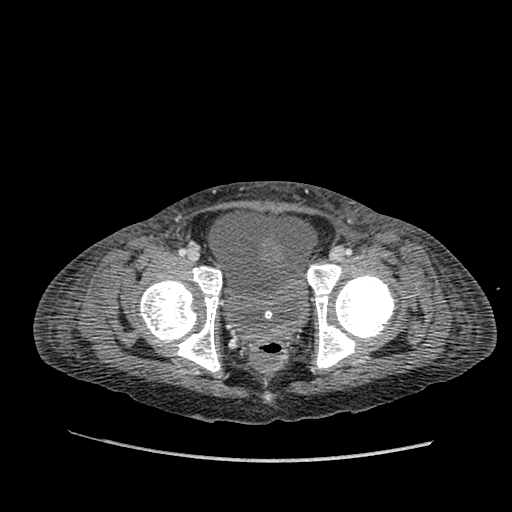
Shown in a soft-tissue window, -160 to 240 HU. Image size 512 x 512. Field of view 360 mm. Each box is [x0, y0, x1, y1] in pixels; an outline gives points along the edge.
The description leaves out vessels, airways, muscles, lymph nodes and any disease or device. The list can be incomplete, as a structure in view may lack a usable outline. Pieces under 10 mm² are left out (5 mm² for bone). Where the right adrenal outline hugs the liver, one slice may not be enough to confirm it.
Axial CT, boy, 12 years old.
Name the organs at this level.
Right femoral head, urinary bladder, rectum and left femoral head.
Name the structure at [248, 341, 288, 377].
Rectum.
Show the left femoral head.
Outline 359,277 379,279 387,286 394,299 393,309 384,327 379,333 368,337 357,336 349,332 340,323 336,314 336,300 340,292 346,284.
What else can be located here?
Right femoral head: outline 166,281 180,283 188,290 193,299 191,310 195,318 192,326 185,334 170,340 162,340 156,337 144,320 140,310 140,303 144,292 150,286
Urinary bladder: outline 292,277 302,277 306,284 307,315 303,325 295,332 279,337 254,339 241,337 228,319 226,302 235,297 274,296; [259, 235, 282, 263]
Other bones: outline 202,266 218,270 221,274 221,286 217,295 218,303 215,308 213,330 214,347 219,363 219,369 216,371 209,370 177,353 179,349 178,344 191,335 198,334 203,329 206,322 207,308 204,300 207,297 211,298 212,295 202,291 199,284 193,279 194,275 192,272 194,268 198,269; outline 324,264 333,264 341,268 339,277 333,287 329,293 325,294 328,301 326,323 338,329 355,343 352,353 326,368 319,367 316,363 319,347 319,324 315,299 325,295 323,293 317,295 307,279 308,270 313,265
Skin surface: outline 255,181 319,186 431,235 467,269 484,292 495,320 495,343 491,351 451,379 371,409 262,425 229,420 199,421 168,413 123,393 76,379 52,367 40,356 34,341 34,317 38,303 54,277 75,257 110,234 144,220 191,194 223,184